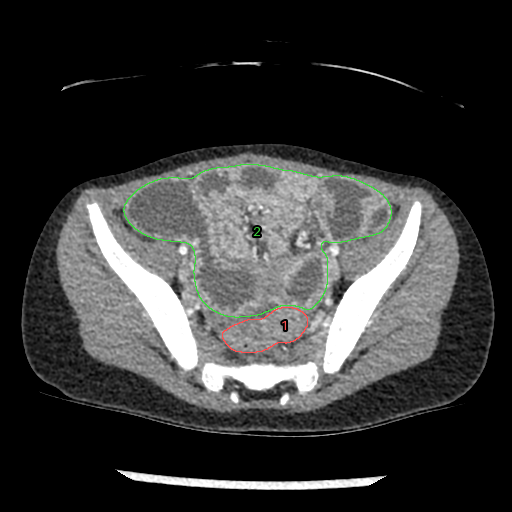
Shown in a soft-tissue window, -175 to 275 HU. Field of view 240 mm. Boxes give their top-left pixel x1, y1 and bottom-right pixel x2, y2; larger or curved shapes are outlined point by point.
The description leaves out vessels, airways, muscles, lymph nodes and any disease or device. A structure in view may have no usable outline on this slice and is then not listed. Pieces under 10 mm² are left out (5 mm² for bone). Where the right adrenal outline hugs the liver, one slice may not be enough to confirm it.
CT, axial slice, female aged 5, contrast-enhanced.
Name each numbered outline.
1: large bowel
2: small bowel
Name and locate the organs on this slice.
Small bowel at outline [240, 164, 265, 165, 318, 177, 347, 176, 379, 191, 390, 205, 390, 219, 381, 232, 321, 244, 327, 257, 327, 284, 320, 300, 310, 309, 281, 305, 261, 314, 239, 317, 212, 310, 196, 290, 192, 247, 185, 242, 147, 236, 135, 229, 124, 215, 127, 199, 149, 182, 168, 177, 191, 178, 204, 170]. Large bowel: outline [281, 307, 296, 308, 307, 317, 307, 326, 295, 340, 286, 343, 278, 342, 267, 349, 256, 352, 235, 351, 223, 340, 222, 332, 230, 326, 247, 319, 263, 318, 273, 310]. Bone: outline [95, 202, 122, 249, 136, 263, 166, 283, 186, 311, 198, 356, 196, 365, 190, 369, 184, 369, 172, 356, 141, 302, 101, 252, 87, 208, 88, 204]; outline [309, 362, 315, 364, 318, 376, 315, 385, 310, 390, 304, 392, 300, 392, 296, 382, 292, 378, 283, 379, 270, 387, 253, 389, 242, 381, 228, 375, 223, 378, 221, 388, 217, 391, 209, 389, 202, 380, 202, 370, 207, 363, 238, 368, 252, 364, 271, 364, 276, 367, 298, 366]; x1=231 y1=393 x2=237 y2=402; x1=280 y1=394 x2=288 y2=404; outline [416, 201, 421, 205, 420, 223, 414, 248, 405, 267, 380, 298, 369, 318, 370, 323, 365, 326, 339, 368, 331, 373, 324, 371, 328, 330, 345, 292, 359, 277, 374, 268, 394, 246]. Body surface (skin): outline [262, 143, 310, 148, 414, 176, 436, 186, 457, 206, 483, 253, 493, 297, 489, 351, 480, 374, 469, 389, 444, 407, 375, 427, 344, 433, 287, 436, 263, 432, 226, 434, 178, 427, 85, 405, 46, 383, 33, 369, 25, 352, 22, 301, 34, 248, 59, 202, 71, 190, 89, 180, 131, 170, 167, 156, 205, 147].